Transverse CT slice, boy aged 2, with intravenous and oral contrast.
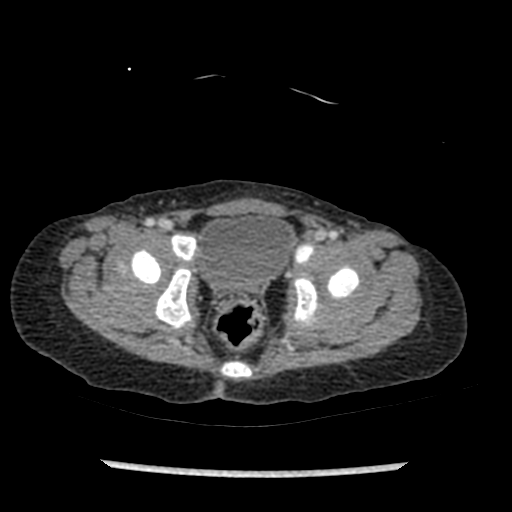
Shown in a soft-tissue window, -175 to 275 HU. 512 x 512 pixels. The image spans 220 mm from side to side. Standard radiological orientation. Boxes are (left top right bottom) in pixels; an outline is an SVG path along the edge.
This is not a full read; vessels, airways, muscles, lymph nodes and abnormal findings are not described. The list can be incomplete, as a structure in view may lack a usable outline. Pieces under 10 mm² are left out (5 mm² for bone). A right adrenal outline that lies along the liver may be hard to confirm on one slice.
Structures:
[{"structure": "right femoral head", "location": ["(131 249 161 284)"]},
{"structure": "urinary bladder", "location": ["outline M256 216L283 220L293 230L294 247L285 266L272 277L252 284L211 283L202 271L198 255L204 231L222 220Z"]},
{"structure": "rectum", "location": ["outline M231 294L252 295L261 301L264 309L265 329L263 339L255 348L242 354H234L223 349L217 343L212 330V315L215 308L224 297Z"]},
{"structure": "left femoral head", "location": ["(326 267 360 299)"]},
{"structure": "other bones", "location": ["(156 269 190 327)", "(172 235 195 260)", "(222 362 251 376)", "(295 278 316 321)", "(296 246 312 262)"]},
{"structure": "outer skin contour", "location": ["outline M211 180H245L296 189L381 223L433 254L454 277L465 305L466 332L457 355L442 370L424 379L322 401L183 404L92 385L33 349L22 338L12 316L11 282L22 253L41 230L57 220L137 194Z"]}]